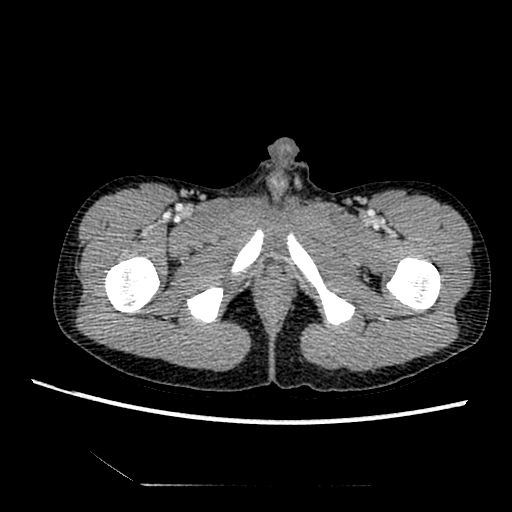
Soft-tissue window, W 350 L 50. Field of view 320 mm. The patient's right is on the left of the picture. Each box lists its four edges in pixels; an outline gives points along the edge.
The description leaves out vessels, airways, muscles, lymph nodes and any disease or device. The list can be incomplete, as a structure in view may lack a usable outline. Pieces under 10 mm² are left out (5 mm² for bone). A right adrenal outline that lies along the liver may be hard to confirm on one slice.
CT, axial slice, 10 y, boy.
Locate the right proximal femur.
Outline (135, 257) (146, 258) (153, 264) (159, 279) (159, 284) (155, 292) (143, 305) (135, 310) (124, 312) (117, 309) (110, 301) (106, 293) (105, 278) (112, 267); 8.9 cm².
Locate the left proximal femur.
Outline (404, 258) (427, 262) (436, 268) (439, 274) (439, 290) (435, 300) (429, 307) (412, 307) (396, 298) (389, 291) (387, 285) (394, 275) (399, 262); 7.9 cm².
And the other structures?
Other bones: outline (211, 287) (221, 288) (222, 298) (215, 318) (210, 322) (205, 322) (192, 315) (191, 311) (188, 308) (187, 301) (190, 298); outline (258, 230) (261, 230) (263, 236) (261, 247) (257, 257) (242, 270) (236, 272) (232, 271) (232, 267) (238, 254); outline (290, 234) (311, 258) (325, 287) (353, 306) (354, 311) (348, 320) (338, 324) (333, 324) (328, 321) (318, 291) (291, 258) (287, 243) (287, 238)
Skin surface: outline (281, 139) (294, 144) (312, 179) (325, 189) (344, 190) (371, 182) (414, 180) (442, 188) (464, 206) (483, 237) (491, 272) (487, 322) (479, 338) (468, 349) (413, 377) (365, 391) (330, 393) (263, 387) (239, 392) (204, 392) (158, 385) (126, 375) (97, 360) (63, 334) (53, 307) (56, 269) (68, 227) (89, 196) (112, 180) (132, 175) (163, 176) (208, 187) (227, 186) (250, 173) (270, 147)